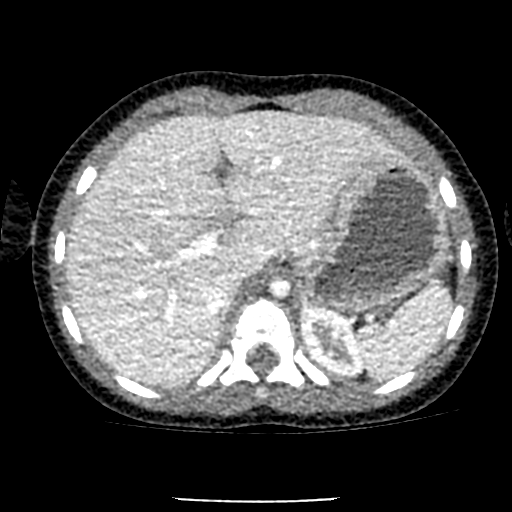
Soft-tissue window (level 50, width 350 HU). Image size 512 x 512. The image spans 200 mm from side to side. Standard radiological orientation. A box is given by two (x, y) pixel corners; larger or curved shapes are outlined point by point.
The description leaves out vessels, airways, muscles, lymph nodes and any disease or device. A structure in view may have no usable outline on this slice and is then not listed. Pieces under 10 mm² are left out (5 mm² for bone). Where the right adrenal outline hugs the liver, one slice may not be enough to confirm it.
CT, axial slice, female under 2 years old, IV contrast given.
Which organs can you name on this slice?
Spinal canal, liver, spleen, stomach, pancreas, right adrenal gland, left adrenal gland and left kidney.
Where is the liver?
Outline (264, 110) (339, 119) (367, 126) (395, 149) (358, 179) (320, 238) (307, 238) (296, 243) (288, 252) (248, 275) (227, 297) (219, 313) (213, 355) (193, 381) (167, 388) (122, 373) (94, 348) (72, 307) (66, 253) (70, 230) (80, 207) (111, 158) (147, 127) (181, 116) (223, 116).
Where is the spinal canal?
Outline (257, 343) (270, 344) (279, 356) (278, 363) (268, 372) (257, 371) (249, 364) (247, 360) (248, 352) (252, 346).
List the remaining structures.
- Spleen: outline (432, 281) (442, 284) (452, 299) (449, 324) (440, 345) (428, 358) (411, 369) (386, 380) (372, 379) (356, 341) (356, 334) (394, 314)
- Stomach: outline (392, 156) (404, 156) (413, 161) (435, 188) (447, 223) (447, 256) (426, 281) (393, 299) (356, 309) (330, 305) (314, 293) (324, 264) (322, 242) (357, 183) (377, 164)
- Pancreas: outline (308, 240) (315, 240) (321, 246) (321, 264) (317, 271) (308, 275) (300, 275) (295, 267) (293, 250) (298, 245)
- Right adrenal gland: outline (230, 296) (234, 297) (225, 313) (222, 338) (219, 344) (217, 345) (217, 339) (221, 329) (222, 309)
- Left adrenal gland: (295, 277)-(312, 309)
- Left kidney: outline (309, 307) (332, 310) (340, 314) (349, 323) (362, 358) (362, 368) (359, 373) (352, 377) (339, 377) (323, 367) (310, 354) (300, 329) (302, 314)
- Bones: (54, 232)-(65, 262); (62, 306)-(81, 342); (76, 167)-(96, 194); (116, 375)-(158, 397); outline (261, 299) (271, 302) (284, 313) (293, 338) (293, 353) (301, 350) (306, 359) (327, 378) (326, 384) (316, 383) (295, 360) (293, 363) (303, 378) (301, 384) (295, 386) (282, 380) (268, 381) (267, 377) (280, 363) (280, 355) (266, 341) (254, 344) (245, 355) (244, 361) (256, 375) (257, 381) (239, 379) (225, 385) (220, 377) (229, 369) (228, 364) (210, 384) (198, 384) (198, 380) (219, 361) (224, 350) (234, 355) (231, 341) (236, 336) (235, 326) (245, 308); (375, 371)-(414, 393); (439, 177)-(456, 205); (446, 306)-(463, 338); (460, 240)-(471, 268)
- Skin surface: outline (191, 71) (267, 75) (330, 73) (366, 80) (410, 101) (457, 148) (479, 184) (498, 228) (497, 283) (489, 318) (473, 355) (456, 380) (431, 404) (393, 423) (354, 430) (307, 431) (259, 426) (224, 432) (177, 431) (152, 427) (108, 409) (69, 372) (48, 335) (29, 272) (18, 263) (1, 263) (4, 213) (1, 206) (14, 196) (39, 190) (73, 142) (118, 100) (160, 78)